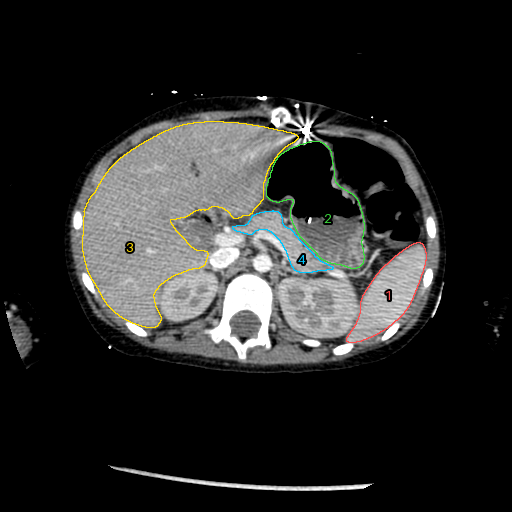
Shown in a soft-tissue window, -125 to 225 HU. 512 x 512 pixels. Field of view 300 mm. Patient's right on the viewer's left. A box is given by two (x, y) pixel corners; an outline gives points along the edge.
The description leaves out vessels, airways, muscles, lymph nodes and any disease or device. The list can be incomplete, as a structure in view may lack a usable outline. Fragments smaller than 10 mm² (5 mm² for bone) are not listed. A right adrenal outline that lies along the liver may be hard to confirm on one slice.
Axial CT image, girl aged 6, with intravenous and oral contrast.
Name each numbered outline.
1: spleen
2: stomach
3: liver
4: pancreas
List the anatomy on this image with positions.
- Vertebral canal: outline (242, 310) (249, 310) (254, 312) (260, 320) (258, 328) (254, 333) (250, 335) (238, 334) (234, 330) (230, 322) (231, 318) (237, 312)
- Liver: outline (204, 121) (264, 126) (294, 133) (298, 138) (286, 146) (270, 165) (263, 183) (263, 199) (249, 215) (233, 218) (223, 208) (212, 206) (170, 220) (192, 247) (207, 251) (208, 255) (203, 266) (176, 274) (158, 287) (153, 296) (161, 320) (155, 327) (141, 326) (115, 313) (91, 279) (82, 251) (83, 211) (105, 173) (124, 154) (165, 130)
- Gallbladder: outline (190, 219) (198, 219) (203, 224) (209, 224) (211, 226) (214, 239) (210, 247) (199, 248) (194, 246) (174, 223) (175, 221) (181, 222)
- Spleen: outline (416, 242) (423, 244) (426, 260) (407, 309) (379, 333) (361, 341) (346, 341) (358, 318) (362, 295) (375, 275) (395, 255)
- Stomach: outline (309, 141) (320, 141) (328, 146) (335, 181) (359, 202) (364, 222) (361, 241) (364, 259) (359, 267) (350, 268) (321, 259) (299, 236) (292, 223) (290, 208) (293, 201) (276, 202) (266, 196) (266, 185) (277, 157) (289, 148)
- Pancreas: outline (272, 210) (278, 211) (281, 214) (283, 224) (290, 228) (316, 257) (333, 268) (312, 272) (296, 271) (291, 266) (282, 244) (270, 231) (259, 229) (252, 234) (247, 234) (232, 228) (232, 226) (246, 224) (251, 216) (256, 213)
- Duodenum: (201, 214)-(213, 224)
- Large bowel: outline (338, 136) (353, 136) (372, 142) (389, 152) (402, 165) (417, 197) (416, 217) (420, 232) (415, 241) (392, 246) (373, 235) (366, 218) (364, 198) (343, 182) (336, 168) (332, 140)
- Right kidney: outline (195, 270) (208, 272) (216, 277) (217, 289) (215, 294) (210, 303) (199, 314) (188, 319) (172, 321) (160, 309) (158, 294) (166, 283)
- Left kidney: outline (287, 277) (331, 278) (348, 282) (353, 288) (358, 304) (357, 314) (350, 329) (345, 334) (335, 337) (313, 337) (294, 330) (284, 315) (278, 294) (280, 282)
- Bone: (74, 212)-(82, 229); (82, 273)-(94, 292); (126, 322)-(146, 335); outline (248, 274) (263, 280) (271, 291) (271, 311) (267, 327) (269, 347) (266, 347) (265, 344) (248, 346) (245, 350) (245, 357) (241, 358) (229, 341) (223, 338) (215, 341) (209, 332) (217, 327) (221, 321) (226, 290) (229, 284) (236, 278) with a hole (241, 309) (250, 309) (258, 315) (262, 323) (258, 336) (255, 339) (248, 340) (243, 345) (229, 335) (229, 319); (304, 340)-(319, 345); (334, 343)-(352, 354); (382, 323)-(398, 339); (423, 269)-(432, 287); (426, 217)-(435, 237)
- Body surface (skin): outline (8, 292) (15, 292) (21, 295) (35, 309) (43, 324) (45, 330) (45, 348) (41, 356) (34, 361) (28, 361) (21, 355) (14, 339) (8, 314) (6, 312) (6, 306) (4, 304) (4, 296); outline (200, 96) (283, 96) (314, 102) (376, 122) (398, 134) (409, 145) (441, 208) (445, 226) (445, 274) (435, 311) (408, 343) (382, 359) (344, 369) (242, 373) (129, 355) (109, 345) (96, 332) (78, 302) (64, 257) (64, 222) (74, 185) (92, 155) (109, 140) (167, 106); outline (505, 296) (507, 297) (507, 299) (504, 309) (504, 315) (502, 318) (502, 323) (498, 333) (497, 340) (495, 344) (491, 347) (486, 340) (486, 319) (493, 306) (501, 298)